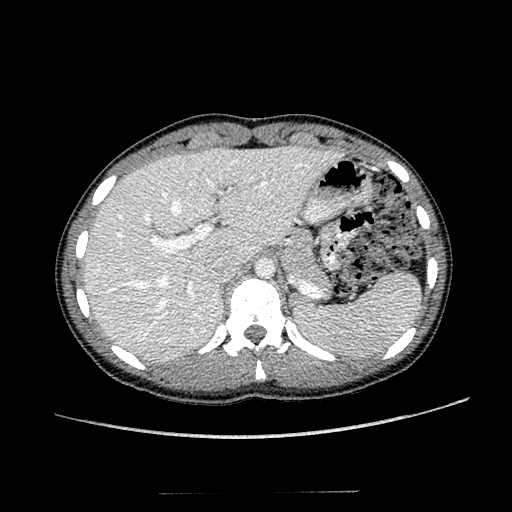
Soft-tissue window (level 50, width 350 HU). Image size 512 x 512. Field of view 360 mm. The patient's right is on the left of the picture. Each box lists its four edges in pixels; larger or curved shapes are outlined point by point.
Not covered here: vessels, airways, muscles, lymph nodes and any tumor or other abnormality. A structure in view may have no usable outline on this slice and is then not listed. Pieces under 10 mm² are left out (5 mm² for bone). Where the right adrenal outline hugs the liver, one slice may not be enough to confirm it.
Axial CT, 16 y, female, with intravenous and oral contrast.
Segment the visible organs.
Vertebral canal at outline (250, 326) (260, 326) (264, 328) (266, 331) (265, 335) (256, 343) (245, 336) (245, 331). The liver is at outline (287, 146) (342, 153) (314, 173) (287, 232) (263, 246) (223, 285) (223, 312) (207, 340) (179, 357) (148, 360) (107, 337) (92, 311) (85, 283) (85, 260) (98, 211) (115, 186) (138, 168) (175, 154) (218, 148). The spleen is at outline (396, 272) (408, 272) (416, 278) (421, 302) (407, 329) (377, 356) (341, 355) (313, 344) (300, 332) (294, 316) (297, 305) (350, 304) (362, 297) (378, 280). Stomach at outline (342, 156) (355, 156) (365, 161) (373, 189) (371, 199) (344, 210) (317, 225) (305, 222) (299, 213) (310, 185) (325, 166). Pancreas at outline (297, 228) (306, 228) (311, 232) (313, 256) (315, 262) (329, 280) (330, 288) (327, 291) (318, 284) (292, 272) (284, 265) (282, 254) (284, 250) (291, 244) (292, 235); outline (294, 292) (306, 295) (312, 298) (314, 301) (298, 302) (291, 305) (289, 303) (288, 297). The small bowel is at outline (370, 207) (373, 211) (373, 224) (370, 227) (354, 234) (347, 241) (339, 254) (335, 268) (333, 270) (328, 269) (324, 265) (320, 250) (320, 228) (346, 214). Large bowel: outline (376, 170) (390, 172) (403, 185) (413, 208) (420, 256) (406, 267) (382, 273) (355, 295) (338, 298) (333, 294) (332, 281) (341, 255) (357, 235) (376, 225) (372, 175). Bone at outline (84, 231) (86, 231) (88, 234) (86, 249) (84, 254) (81, 257) (78, 257) (76, 255) (75, 247) (79, 236); outline (79, 289) (83, 290) (88, 301) (89, 308) (87, 316) (83, 314) (77, 302) (76, 293); outline (111, 176) (115, 178) (113, 186) (99, 203) (94, 204) (92, 199) (95, 191) (104, 180); outline (114, 345) (134, 355) (141, 363) (143, 368) (140, 369) (134, 367) (121, 359) (113, 352) (112, 346); outline (245, 278) (273, 283) (280, 300) (280, 312) (285, 320) (292, 322) (305, 340) (331, 354) (333, 359) (318, 358) (297, 346) (290, 339) (285, 326) (281, 329) (279, 335) (281, 339) (277, 346) (266, 344) (258, 349) (254, 346) (252, 348) (244, 346) (236, 351) (237, 355) (233, 356) (223, 347) (232, 338) (227, 330) (225, 337) (217, 346) (201, 353) (199, 351) (213, 337) (215, 330) (220, 325) (226, 324) (231, 313) (229, 298) with a hole (253, 323) (267, 330) (265, 337) (255, 347) (243, 335) (244, 330); left=255, top=361, right=265, bottom=379; left=278, top=342, right=289, bottom=353; outline (410, 328) (413, 328) (415, 332) (408, 344) (395, 355) (386, 358) (385, 355) (389, 347); outline (389, 161) (398, 163) (407, 172) (407, 181) (402, 181) (390, 169) (387, 163); outline (418, 206) (420, 206) (425, 211) (430, 221) (429, 226) (426, 228) (424, 228) (421, 225) (418, 219) (416, 212); outline (431, 258) (435, 260) (438, 269) (435, 278) (436, 280) (433, 286) (430, 287) (427, 281) (427, 266) (428, 261). Body surface (skin): outline (200, 114) (230, 114) (246, 118) (282, 114) (322, 116) (370, 134) (399, 153) (413, 167) (439, 208) (449, 237) (452, 262) (443, 315) (430, 343) (413, 364) (385, 381) (340, 397) (314, 401) (248, 399) (225, 405) (197, 405) (161, 399) (133, 389) (106, 374) (86, 353) (66, 322) (56, 292) (56, 255) (66, 223) (90, 183) (116, 156) (157, 130).